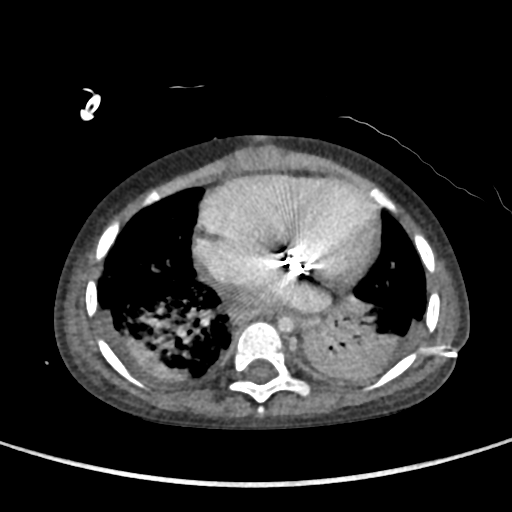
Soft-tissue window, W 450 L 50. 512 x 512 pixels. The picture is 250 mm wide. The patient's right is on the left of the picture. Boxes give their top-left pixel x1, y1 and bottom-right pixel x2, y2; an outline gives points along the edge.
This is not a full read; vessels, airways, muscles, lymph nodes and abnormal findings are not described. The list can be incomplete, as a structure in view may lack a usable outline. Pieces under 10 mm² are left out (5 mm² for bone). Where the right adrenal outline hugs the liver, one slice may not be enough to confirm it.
Transverse CT slice, boy, 2 years old, with contrast.
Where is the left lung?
Outline [384, 213, 394, 218, 406, 233, 419, 258, 425, 278, 425, 309, 420, 319, 412, 320, 403, 334, 382, 328, 378, 310, 355, 293, 358, 284, 380, 253].
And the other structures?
Spinal canal: outline [256, 360, 267, 361, 273, 366, 275, 374, 269, 380, 259, 383, 252, 381, 248, 377, 246, 369, 252, 362]
Right lung: outline [192, 187, 203, 189, 191, 242, 193, 266, 198, 279, 215, 292, 219, 303, 214, 309, 192, 307, 184, 312, 168, 311, 160, 306, 139, 317, 141, 328, 136, 333, 116, 329, 109, 312, 98, 301, 97, 284, 118, 234, 141, 209]; outline [217, 313, 223, 314, 227, 317, 230, 341, 228, 346, 220, 353, 214, 363, 199, 376, 192, 375, 184, 367, 173, 366, 170, 362, 172, 358, 177, 355, 185, 357, 188, 353, 187, 348, 194, 338, 210, 323]
Heart: outline [260, 174, 341, 180, 364, 192, 377, 206, 380, 244, 376, 257, 356, 283, 322, 311, 303, 312, 233, 301, 211, 286, 195, 266, 193, 238, 206, 192, 225, 180]
Esophagus: x1=233 y1=310 x2=254 y2=326
Skeleton: x1=86 y1=281 x2=96 y2=315; x1=96 y1=223 x2=117 y2=258; outline [100, 340, 108, 346, 125, 368, 128, 374, 141, 385, 138, 385, 130, 381, 111, 365, 100, 350, 98, 343]; x1=146 y1=192 x2=158 y2=202; outline [259, 322, 265, 323, 275, 330, 280, 342, 280, 346, 275, 350, 283, 355, 283, 364, 288, 376, 293, 380, 302, 382, 307, 387, 308, 391, 304, 395, 292, 389, 278, 389, 259, 402, 249, 393, 230, 388, 236, 382, 252, 382, 262, 385, 279, 375, 275, 366, 263, 357, 254, 358, 242, 370, 236, 369, 239, 339, 248, 327]; x1=370 y1=189 x2=393 y2=209; outline [412, 354, 415, 355, 413, 361, 401, 373, 381, 385, 371, 387, 396, 364]; x1=415 y1=235 x2=434 y2=271; x1=426 y1=294 x2=439 y2=331
Outer skin contour: outline [244, 134, 305, 136, 344, 146, 390, 170, 429, 207, 451, 245, 463, 278, 469, 307, 469, 328, 451, 372, 426, 399, 390, 415, 349, 423, 293, 429, 206, 429, 156, 423, 124, 413, 93, 395, 70, 372, 54, 334, 54, 301, 66, 257, 90, 213, 113, 188, 143, 166, 193, 144]